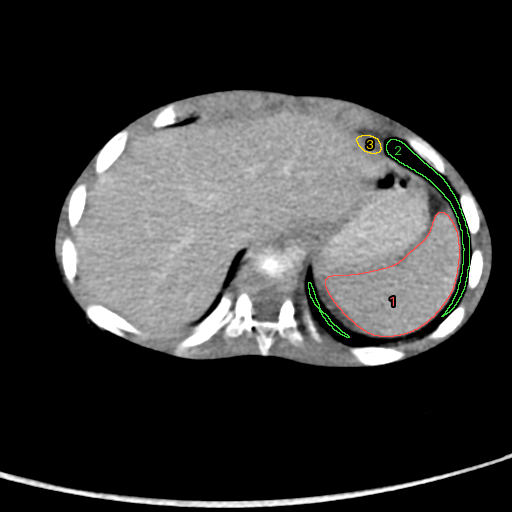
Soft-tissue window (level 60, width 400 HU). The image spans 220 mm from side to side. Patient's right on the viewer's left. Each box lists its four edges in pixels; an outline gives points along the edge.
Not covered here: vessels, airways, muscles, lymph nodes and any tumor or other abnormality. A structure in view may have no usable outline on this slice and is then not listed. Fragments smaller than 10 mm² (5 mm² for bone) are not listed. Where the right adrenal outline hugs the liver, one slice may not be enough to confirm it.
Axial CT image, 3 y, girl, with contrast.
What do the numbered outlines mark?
1: spleen
2: left lung
3: heart
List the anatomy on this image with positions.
Spinal canal: left=253, top=300, right=277, bottom=320
Left lung: outline (308, 282) (311, 283) (320, 309) (328, 316) (335, 325) (349, 337) (340, 334) (327, 323) (310, 297); outline (390, 139) (396, 139) (404, 143) (444, 179) (454, 194) (465, 220) (469, 236) (469, 266) (465, 286) (454, 307) (443, 316) (441, 316) (452, 302) (460, 281) (464, 249) (462, 244) (462, 231) (458, 218) (450, 202) (444, 195) (424, 176) (388, 154) (386, 144)
Heart: left=356, top=135, right=381, bottom=153
Esophagus: left=292, top=226, right=312, bottom=239
Liver: outline (275, 113) (305, 114) (332, 122) (343, 129) (361, 151) (383, 165) (336, 220) (321, 224) (295, 224) (240, 245) (232, 254) (212, 301) (188, 323) (167, 328) (139, 325) (97, 299) (82, 277) (77, 230) (94, 185) (119, 157) (134, 144) (161, 132)
Spleen: outline (438, 212) (449, 216) (458, 236) (458, 267) (450, 295) (433, 317) (413, 331) (393, 336) (366, 332) (336, 305) (326, 289) (325, 279) (397, 263) (426, 237)
Stomach: outline (386, 167) (400, 170) (424, 185) (429, 199) (427, 230) (411, 248) (385, 265) (359, 272) (323, 273) (319, 265) (322, 230) (342, 219) (372, 178)
Skeleton: left=61, top=239, right=77, bottom=281; left=68, top=185, right=86, bottom=226; outline (93, 305) (99, 305) (113, 312) (125, 320) (139, 333) (119, 328) (118, 329) (121, 334) (118, 334) (98, 324) (88, 313) (88, 308); outline (123, 132) (126, 133) (126, 139) (122, 151) (106, 169) (100, 173) (98, 172) (96, 170) (96, 163) (99, 154) (114, 137); left=154, top=106, right=175, bottom=126; outline (244, 293) (251, 303) (251, 319) (258, 323) (277, 323) (279, 321) (281, 307) (289, 300) (293, 308) (292, 318) (295, 322) (295, 326) (284, 328) (282, 330) (283, 334) (281, 334) (278, 329) (272, 327) (253, 325) (249, 331) (243, 329) (236, 335) (228, 335) (226, 332) (228, 325) (226, 323) (201, 343) (180, 348) (181, 344) (191, 336) (196, 328) (218, 307) (224, 297) (230, 301) (228, 310) (235, 317) (236, 303) (239, 297); left=258, top=334, right=271, bottom=353; left=259, top=255, right=291, bottom=275; left=353, top=348, right=402, bottom=364; outline (413, 139) (427, 145) (438, 156) (443, 164) (443, 171) (440, 171) (432, 161) (420, 154) (414, 148) (410, 142); left=431, top=307, right=463, bottom=337; left=461, top=195, right=479, bottom=233; left=469, top=251, right=482, bottom=287
Outer skin contour: outline (227, 89) (265, 89) (349, 100) (387, 116) (444, 159) (477, 203) (490, 245) (490, 264) (483, 290) (469, 316) (454, 333) (431, 349) (395, 363) (328, 368) (262, 357) (182, 359) (107, 335) (83, 318) (64, 289) (55, 257) (58, 217) (70, 187) (94, 154) (139, 116) (181, 98)